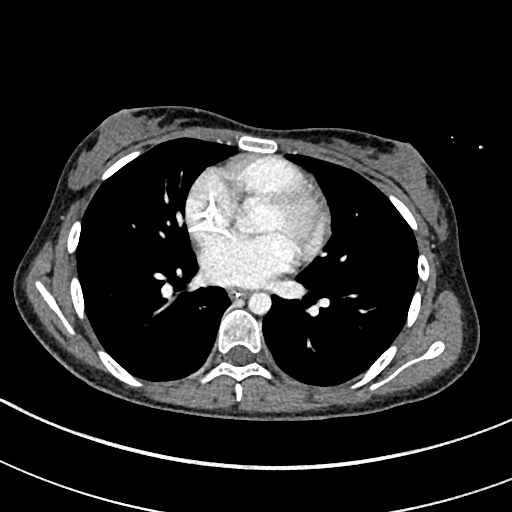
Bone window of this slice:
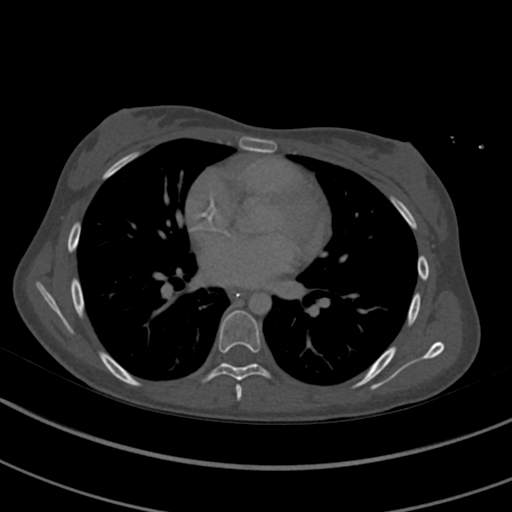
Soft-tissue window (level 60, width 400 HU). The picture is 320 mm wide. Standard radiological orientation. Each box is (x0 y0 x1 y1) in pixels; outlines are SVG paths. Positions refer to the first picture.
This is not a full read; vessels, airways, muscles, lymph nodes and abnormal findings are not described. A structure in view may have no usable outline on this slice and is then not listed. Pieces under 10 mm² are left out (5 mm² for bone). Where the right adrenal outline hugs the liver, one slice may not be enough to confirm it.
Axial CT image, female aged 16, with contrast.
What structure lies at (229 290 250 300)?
Esophagus.
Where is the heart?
Outline M242 153L274 154L298 166L318 185L329 213V233L318 251L293 277L270 288L248 289L201 280L188 232L185 206L196 180L209 167Z; 61.3 cm².
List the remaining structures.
Spinal canal: (228 345 250 365)
Right lung: outline M179 138L223 144L235 151L207 165L189 186L182 210L175 211V221L179 228L186 230L189 250L195 256L197 269L178 291L162 272L155 271L151 275L163 282L159 293L165 301L151 313V317L162 312L182 294L200 288H222L229 304L219 318L215 338L205 360L194 371L176 379H145L124 368L98 338L86 312L76 250L82 220L98 189L133 160L159 144Z with a hole M181 170L184 175L182 186L178 189L177 184Z with a hole M164 182L170 198L167 205L163 202Z with a hole M177 267L184 272L181 278L175 275Z; 93.6 cm²
Left lung: outline M292 156L328 162L364 178L400 214L411 229L417 246V280L398 333L367 368L332 385L306 383L287 373L276 362L262 330L274 296L300 302L311 291L296 277L317 258L328 254L324 248L332 236V213L328 200L314 173L293 161Z with a hole M319 297H329L330 305L312 318L303 310Z with a hole M307 337L310 338L314 352L305 347Z; 79.7 cm²
Right breast: outline M128 110L189 116L193 120L180 127L127 145L110 156L83 187L75 191L70 190L66 186V181L81 150L106 120Z; 14.1 cm²
Left breast: outline M328 136L368 142L400 143L415 150L431 174L443 202L449 225L447 240L442 243L437 238L416 204L394 179L319 143L322 137Z; 16.6 cm²
Bones: outline M36 282H39L54 299L62 315L73 330V333L69 332L60 317L44 299L36 286Z; (67 222 80 252); (70 278 83 317); outline M99 352L107 354L140 385H131L116 377L104 365L100 358Z; outline M133 152H138V154L112 174L105 178H102L107 169L124 156Z; outline M223 362L236 367H242L252 363H256L266 370L271 377L268 378L259 374H251L240 380H237L230 375L222 373L205 382H203L200 379L201 376L210 372Z; (218 310 261 353); (235 384 242 400); (239 136 276 153); outline M392 346H394L396 350L393 357L387 365L369 381L359 386L352 387L364 377L371 366L380 356Z; outline M436 341H440L444 345V349L438 355L433 358L420 359L418 361L411 363L391 379L375 389L370 388L373 384L389 377L404 364L420 358Z; outline M390 196H393L399 200L409 210L417 226L415 229L407 222L394 205L390 199Z; (408 293 420 325); (418 255 429 280)
Skin surface: outline M142 106H189L250 126L280 131L347 128L397 140L414 148L443 185L455 213L458 250L479 323L477 350L467 368L444 389L420 401L366 417L341 416L308 423H236L163 413L109 397L69 371L36 338L22 318L14 299V277L46 215L60 175L72 153L107 118L121 110Z